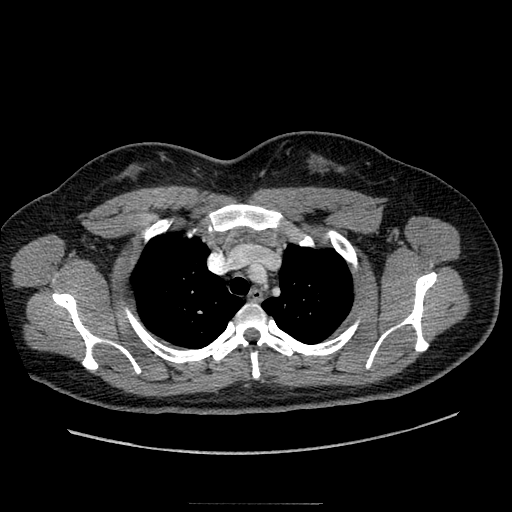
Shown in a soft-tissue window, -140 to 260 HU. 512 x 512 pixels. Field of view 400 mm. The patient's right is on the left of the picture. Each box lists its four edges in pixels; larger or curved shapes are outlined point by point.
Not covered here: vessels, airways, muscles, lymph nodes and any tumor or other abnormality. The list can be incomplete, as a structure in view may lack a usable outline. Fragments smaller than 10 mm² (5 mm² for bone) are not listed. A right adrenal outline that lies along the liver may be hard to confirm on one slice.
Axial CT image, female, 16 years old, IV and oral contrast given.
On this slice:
| Organ or tissue | Where |
|---|---|
| Right breast | outline (146, 141) (173, 144) (204, 154) (216, 161) (220, 176) (205, 186) (158, 184) (127, 189) (77, 214) (65, 209) (63, 192) (76, 171) (112, 149) |
| Right lung | outline (167, 234) (176, 234) (183, 240) (196, 238) (204, 244) (208, 250) (205, 266) (221, 279) (231, 294) (230, 283) (235, 278) (242, 278) (249, 287) (245, 293) (234, 294) (243, 304) (227, 321) (225, 328) (202, 347) (186, 347) (161, 337) (145, 325) (138, 310) (134, 271) (147, 244) (153, 238) |
| Spinal canal | left=244, top=328, right=259, bottom=342 |
| Esophagus | left=248, top=289, right=262, bottom=301 |
| Left breast | outline (302, 131) (330, 132) (369, 144) (381, 154) (381, 166) (369, 178) (339, 181) (281, 175) (255, 165) (253, 154) (261, 143) (276, 136) |
| Left lung | outline (291, 244) (333, 251) (343, 259) (351, 276) (352, 299) (347, 314) (326, 337) (316, 343) (305, 343) (280, 328) (262, 306) (265, 300) (278, 298) (282, 293) (280, 270) (284, 253) |
| Bones | outline (54, 293) (67, 293) (71, 295) (76, 301) (76, 310) (82, 325) (92, 335) (98, 338) (106, 339) (124, 348) (139, 367) (139, 373) (136, 372) (129, 358) (119, 348) (111, 343) (103, 344) (95, 342) (91, 347) (91, 356) (97, 364) (97, 367) (95, 369) (90, 369) (86, 367) (82, 363) (86, 356) (85, 340) (76, 329) (70, 313) (63, 306) (57, 304) (54, 301) (52, 297); outline (128, 312) (156, 341) (180, 351) (204, 348) (213, 342) (230, 322) (235, 327) (238, 323) (242, 323) (251, 312) (258, 318) (263, 318) (266, 325) (273, 320) (280, 330) (307, 345) (321, 344) (335, 339) (350, 327) (356, 324) (356, 326) (342, 346) (325, 355) (305, 355) (297, 351) (286, 355) (265, 341) (259, 345) (257, 342) (261, 336) (260, 332) (254, 327) (247, 327) (242, 333) (247, 345) (238, 343) (219, 360) (214, 359) (210, 354) (200, 360) (177, 363) (158, 355) (144, 343) (127, 317); outline (160, 220) (167, 221) (169, 224) (168, 227) (164, 231) (157, 233) (146, 239) (144, 237) (144, 233) (146, 230); left=209, top=204, right=281, bottom=231; left=251, top=353, right=259, bottom=378; left=299, top=236, right=313, bottom=245; outline (331, 231) (334, 231) (343, 237) (353, 248) (356, 257) (355, 264) (340, 254) (332, 245) (331, 238) (328, 235) (328, 233); outline (432, 272) (436, 274) (436, 280) (426, 290) (424, 294) (422, 302) (423, 310) (420, 318) (421, 333) (423, 339) (428, 344) (427, 347) (421, 351) (416, 350) (416, 329) (411, 323) (405, 323) (395, 329) (392, 329) (385, 336) (378, 346) (370, 366) (366, 367) (370, 354) (381, 336) (388, 330) (400, 324) (412, 312) (414, 308) (413, 306) (415, 299) (415, 283) (418, 278) |
| Skin surface | outline (299, 131) (332, 132) (370, 144) (397, 160) (433, 174) (473, 204) (497, 244) (502, 268) (497, 317) (489, 335) (476, 351) (438, 379) (397, 397) (275, 413) (201, 415) (117, 411) (75, 399) (37, 381) (30, 374) (14, 338) (1, 291) (1, 227) (16, 211) (53, 190) (90, 160) (127, 144) (163, 142) (228, 159) (280, 134) |